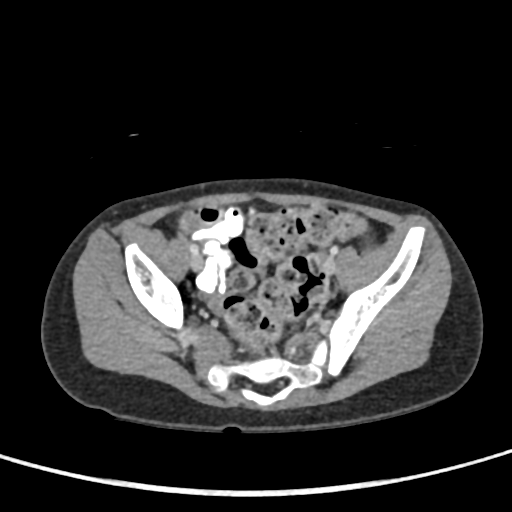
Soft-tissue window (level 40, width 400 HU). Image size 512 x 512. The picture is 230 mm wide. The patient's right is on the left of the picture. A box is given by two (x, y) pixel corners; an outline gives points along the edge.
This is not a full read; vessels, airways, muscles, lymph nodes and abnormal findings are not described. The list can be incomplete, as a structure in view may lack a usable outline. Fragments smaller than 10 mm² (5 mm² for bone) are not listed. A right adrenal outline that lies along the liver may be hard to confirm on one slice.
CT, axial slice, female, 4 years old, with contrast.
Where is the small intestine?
Outline (203, 204) (234, 206) (253, 204) (255, 206) (255, 212) (245, 221) (243, 231) (229, 237) (223, 245) (230, 264) (225, 282) (226, 289) (218, 295) (205, 293) (195, 286) (197, 277) (205, 267) (204, 253) (193, 239) (179, 230) (177, 224) (177, 218) (181, 212).
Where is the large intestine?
Outline (318, 205) (357, 212) (369, 220) (375, 233) (367, 245) (353, 239) (312, 249) (319, 256) (328, 280) (328, 291) (321, 302) (303, 318) (289, 323) (254, 292) (227, 288) (232, 262) (226, 245) (244, 233) (253, 217) (293, 206).
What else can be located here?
- Rectum: outline (239, 292) (249, 293) (257, 298) (280, 320) (283, 326) (283, 331) (278, 340) (272, 343) (264, 353) (250, 351) (234, 338) (220, 313) (222, 299) (228, 294)
- Bones: outline (133, 243) (177, 289) (182, 304) (182, 323) (179, 328) (171, 327) (161, 322) (150, 313) (135, 294) (127, 274) (125, 259) (125, 250) (127, 246); outline (322, 342) (325, 343) (326, 354) (324, 362) (317, 366) (321, 372) (319, 380) (303, 387) (295, 387) (284, 398) (268, 404) (263, 405) (248, 399) (243, 394) (243, 391) (249, 390) (261, 396) (273, 397) (292, 383) (290, 376) (280, 375) (267, 381) (256, 381) (247, 375) (232, 371) (226, 377) (227, 384) (225, 388) (221, 390) (218, 385) (211, 383) (208, 378) (210, 370) (215, 366) (224, 369) (245, 364) (249, 365) (273, 358) (293, 364) (308, 365) (312, 362) (314, 353); outline (412, 227) (422, 227) (424, 231) (419, 253) (409, 277) (375, 315) (338, 373) (331, 374) (328, 371) (330, 332) (346, 300) (355, 291) (374, 282) (388, 269)
- Skin surface: outline (268, 177) (318, 180) (402, 200) (425, 209) (441, 223) (471, 272) (482, 312) (479, 357) (461, 388) (439, 403) (387, 419) (331, 429) (279, 433) (188, 431) (141, 425) (112, 417) (69, 395) (48, 366) (42, 347) (41, 327) (48, 285) (58, 262) (79, 232) (102, 211) (124, 200) (206, 181)